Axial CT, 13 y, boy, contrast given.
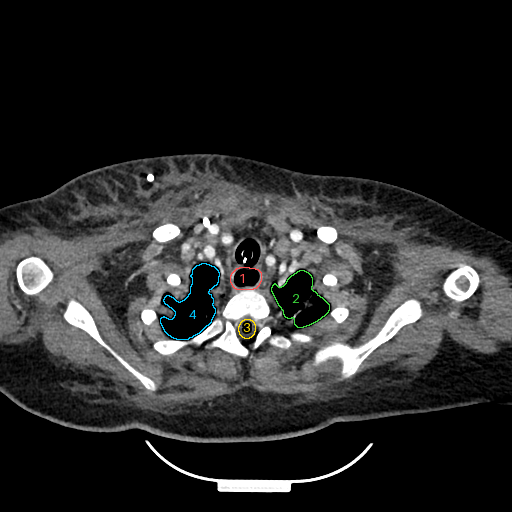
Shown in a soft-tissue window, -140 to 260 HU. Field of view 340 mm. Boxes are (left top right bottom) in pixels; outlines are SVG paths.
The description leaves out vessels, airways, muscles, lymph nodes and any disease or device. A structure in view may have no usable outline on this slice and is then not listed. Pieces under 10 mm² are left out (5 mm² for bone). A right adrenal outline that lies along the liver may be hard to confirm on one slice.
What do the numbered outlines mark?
1: esophagus
2: left lung
3: spinal canal
4: right lung
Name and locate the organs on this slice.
The right lung is at outline M201 263L214 266L219 272L217 284L208 292L213 298L212 304L215 308V313L211 322L199 333L188 339L173 338L164 331L160 323L161 317L164 316L171 319L175 314L164 303L163 299L166 295H169L179 302L183 300L190 292L192 269Z. The esophagus is at (230 267 261 289). Spinal canal at (238 319 255 338). The left lung is at outline M299 270H304L311 275V288L329 304V310L324 316L303 327H297L292 317L287 318L284 316L283 311L271 291V287L274 283L279 287L282 286L291 275Z. The bones are at (16 257 52 294); outline M71 301L78 303L87 311L94 322L100 338L117 356L134 370L152 381L154 385L152 389L147 388L116 356L85 330L67 321L64 317V314Z; (141 309 155 324); (153 224 179 241); (154 341 185 354); (167 274 180 285); outline M215 321H219L221 323L220 330L217 333L204 339L199 343L193 340Z; outline M226 322H229L232 325L235 330V334L238 341L247 350V353L245 355L232 353L216 345H213V343L226 331Z; (223 290 269 319); (255 327 270 347); (271 338 290 347); (294 334 309 341); outline M409 300H414L418 303L420 316L415 321L403 325L389 339L373 349L353 373L346 375L343 372V360L336 355L329 356L321 361H316L317 354L320 351L336 344H341L351 349L363 346L372 340L381 331L391 315Z; (317 227 336 243); (323 274 337 285); (331 307 348 322); (444 266 478 300). Skin surface: outline M178 154H227L300 172L384 182L430 198L510 239V405L474 403L437 411L341 421L284 439L204 443L160 437L138 430L105 432L67 427L31 413L2 395L0 208L48 194L98 168L129 160Z.